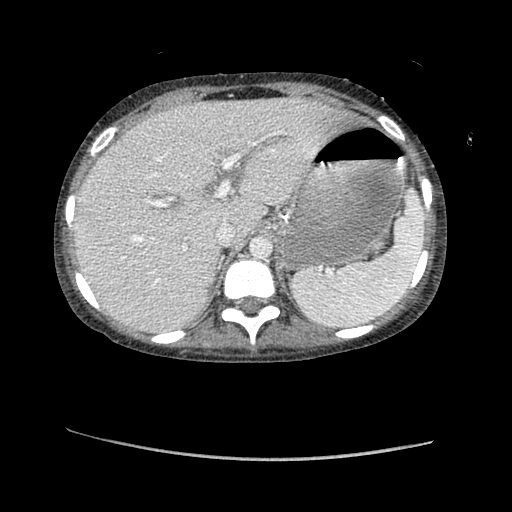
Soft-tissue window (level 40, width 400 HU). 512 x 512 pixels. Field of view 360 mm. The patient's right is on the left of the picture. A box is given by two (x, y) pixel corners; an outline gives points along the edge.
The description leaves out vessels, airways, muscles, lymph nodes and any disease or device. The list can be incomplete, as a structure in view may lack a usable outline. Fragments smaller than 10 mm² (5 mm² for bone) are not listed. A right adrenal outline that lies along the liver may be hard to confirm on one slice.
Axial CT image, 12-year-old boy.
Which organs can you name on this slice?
Spinal canal, liver, spleen, stomach and right adrenal gland.
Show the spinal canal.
Outline (246, 297) (257, 298) (258, 308) (255, 312) (246, 312) (241, 308) (241, 300).
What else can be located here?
- Liver: outline (280, 98) (317, 100) (356, 112) (372, 123) (343, 129) (327, 138) (305, 164) (288, 200) (280, 207) (272, 207) (239, 243) (219, 251) (207, 295) (191, 321) (174, 330) (151, 332) (118, 319) (97, 298) (82, 273) (76, 254) (76, 203) (90, 168) (122, 134) (164, 110) (203, 101); 192.2 cm²
- Spleen: outline (410, 186) (417, 191) (422, 205) (423, 238) (413, 273) (398, 301) (379, 317) (355, 326) (327, 326) (305, 316) (297, 307) (291, 290) (295, 273) (318, 267) (335, 271) (345, 265) (374, 260) (386, 253) (394, 244) (393, 225) (403, 213); 40.4 cm²
- Stomach: outline (365, 126) (375, 126) (395, 138) (406, 159) (403, 199) (385, 242) (373, 253) (351, 261) (298, 269) (284, 267) (280, 257) (282, 230) (275, 216) (292, 201) (316, 153) (335, 136); 66.2 cm²
- Right adrenal gland: (215, 253)-(225, 274)
- Bones: outline (71, 196) (74, 196) (74, 216) (69, 224) (66, 219) (65, 210) (67, 201); outline (78, 273) (80, 273) (85, 279) (89, 288) (92, 291) (98, 304) (97, 307) (92, 305) (82, 295) (76, 282) (76, 274); outline (109, 128) (115, 128) (112, 137) (106, 145) (92, 154) (91, 149) (94, 143) (100, 135); outline (178, 330) (182, 332) (183, 335) (173, 342) (159, 343) (152, 339) (153, 337) (161, 333) (167, 333); outline (268, 306) (273, 306) (277, 308) (279, 313) (276, 317) (266, 320) (260, 325) (255, 334) (253, 343) (250, 341) (250, 335) (248, 331) (240, 323) (236, 321) (227, 321) (221, 316) (224, 310) (231, 308) (239, 310) (246, 317) (254, 318) (264, 308); outline (241, 261) (255, 261) (267, 267) (274, 289) (270, 295) (260, 297) (257, 295) (248, 294) (238, 298) (232, 298) (225, 294) (225, 278) (227, 271) (232, 264); outline (364, 325) (370, 325) (372, 327) (370, 330) (359, 336) (345, 338) (340, 337) (336, 334) (337, 332) (343, 329); outline (381, 116) (384, 116) (391, 120) (398, 127) (403, 135) (403, 139) (396, 137) (382, 125) (379, 120); outline (423, 251) (427, 253) (426, 265) (421, 277) (415, 285) (412, 286) (411, 279) (419, 257); outline (424, 179) (428, 181) (431, 190) (431, 201) (429, 207) (426, 206) (423, 198) (421, 184) (422, 180)
- Skin surface: outline (242, 72) (311, 72) (349, 80) (383, 99) (423, 144) (443, 191) (447, 243) (437, 290) (425, 310) (404, 329) (376, 343) (322, 357) (265, 363) (218, 363) (163, 357) (131, 349) (85, 324) (70, 307) (54, 263) (54, 218) (64, 177) (86, 135) (115, 104) (146, 86) (188, 76)